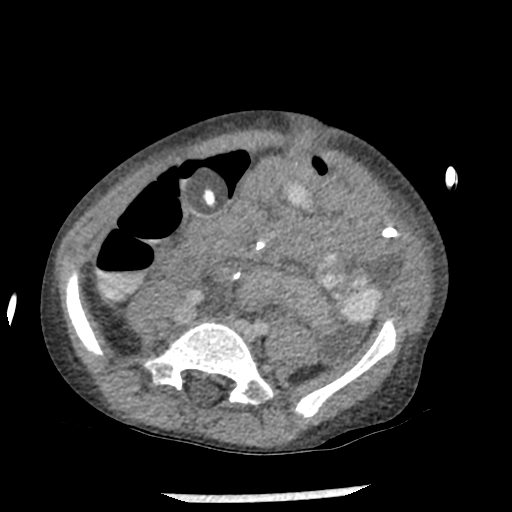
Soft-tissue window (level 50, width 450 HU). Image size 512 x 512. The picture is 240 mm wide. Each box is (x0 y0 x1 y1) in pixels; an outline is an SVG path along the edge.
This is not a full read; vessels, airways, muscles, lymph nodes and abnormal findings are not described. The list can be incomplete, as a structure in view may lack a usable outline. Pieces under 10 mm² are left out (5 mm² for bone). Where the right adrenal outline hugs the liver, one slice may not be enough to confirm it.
CT, axial slice, male, 5 years old, IV contrast given.
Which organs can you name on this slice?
Large intestine and small intestine.
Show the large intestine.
Outline M231 148L247 150L251 163L227 205L212 216L190 215L176 235L155 246V259L136 288L120 301H106L94 283V257L105 235L132 198L167 167L185 159Z; outline M224 262L252 264L311 280L331 302L338 319L337 332L329 339H322L300 319L278 308L243 311L210 278L213 268Z.
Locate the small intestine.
Outline M290 147L322 156L353 178L388 210L403 239L404 254L399 273L364 338L352 353L334 363L321 359L318 346L338 334L340 317L328 293L302 263L215 257L184 282L169 280L155 266L160 246L177 237L190 218H213L228 207L242 180L263 152Z.
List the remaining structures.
Skeleton: outline M74 273L77 276V286L80 304L99 348L102 352L100 354H96L90 351L84 345L77 334L68 313L66 304V288L69 279Z; outline M204 323L226 326L241 338L257 373L272 391L270 397L257 403L231 402L230 394L237 385L232 378L196 368H186L179 373L182 380L180 389L154 381L153 374L145 364L163 355L185 333Z; outline M388 320L391 321L395 330V345L393 349L355 378L333 392L325 399L313 415L305 417L299 413L296 410V406L301 399L333 382L349 371L371 347L383 325Z
Outer skin contour: outline M246 110L305 114L350 132L379 150L405 175L424 200L441 235L448 263L445 305L427 346L417 385L405 407L385 422L297 453H233L156 437L128 427L91 405L67 383L50 356L41 325L40 296L48 256L60 228L78 202L110 171L146 146L207 118Z